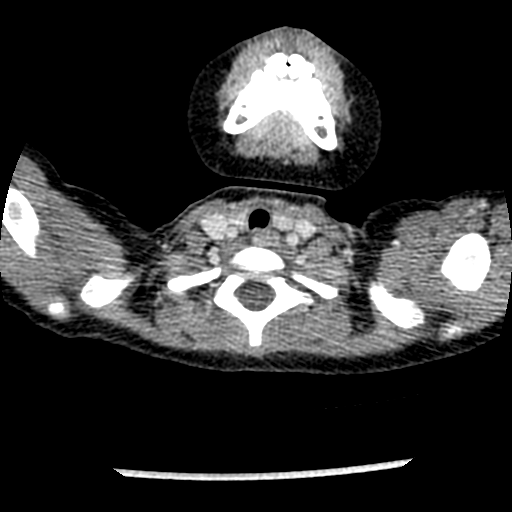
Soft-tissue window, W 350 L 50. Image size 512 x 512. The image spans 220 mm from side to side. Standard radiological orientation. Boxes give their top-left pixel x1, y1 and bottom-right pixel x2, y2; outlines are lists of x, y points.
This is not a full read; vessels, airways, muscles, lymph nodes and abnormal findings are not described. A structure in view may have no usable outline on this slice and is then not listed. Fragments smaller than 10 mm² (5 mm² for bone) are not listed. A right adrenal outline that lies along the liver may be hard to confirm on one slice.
Pediatric CT, axial slice, male, 4 years old, with intravenous and oral contrast.
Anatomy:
Vertebral canal: x1=234 y1=281 x2=275 y2=311
Esophagus: x1=252 y1=229 x2=279 y2=246
Bone: x1=3 y1=189 x2=38 y2=256; x1=49 y1=303 x2=63 y2=313; x1=81 y1=276 x2=129 y2=307; outline [218, 267, 220, 269, 219, 274, 207, 282, 192, 285, 180, 292, 175, 292, 168, 287, 168, 282, 173, 278, 179, 276, 193, 275]; outline [233, 274, 240, 275, 243, 281, 232, 294, 250, 311, 261, 311, 274, 300, 276, 296, 275, 290, 267, 281, 272, 277, 283, 278, 291, 288, 307, 294, 304, 297, 310, 298, 312, 301, 309, 303, 298, 303, 270, 319, 262, 328, 261, 342, 258, 345, 250, 345, 249, 332, 244, 323, 214, 301, 220, 286, 228, 276]; outline [275, 53, 286, 56, 298, 54, 314, 65, 311, 76, 321, 82, 321, 91, 329, 103, 334, 121, 336, 145, 332, 149, 324, 149, 311, 140, 286, 109, 276, 109, 264, 115, 256, 125, 240, 133, 234, 134, 224, 129, 230, 109, 249, 84, 252, 73, 256, 69, 262, 70]; x1=232 y1=247 x2=283 y2=273; x1=293 y1=274 x2=336 y2=298; outline [380, 285, 394, 298, 402, 298, 411, 301, 413, 303, 413, 307, 420, 311, 422, 321, 410, 327, 402, 327, 383, 315, 371, 298, 370, 292, 370, 289, 373, 286]; x1=441 y1=233 x2=490 y2=290; x1=448 y1=326 x2=458 y2=334
Body surface (skin): outline [282, 27, 305, 30, 346, 56, 366, 75, 379, 100, 382, 129, 377, 154, 362, 177, 332, 198, 331, 205, 337, 214, 356, 219, 389, 202, 440, 198, 472, 189, 491, 190, 509, 206, 510, 305, 498, 330, 488, 341, 452, 357, 370, 374, 214, 371, 149, 357, 109, 343, 53, 333, 32, 322, 1, 297, 1, 202, 19, 162, 26, 154, 40, 154, 66, 179, 103, 196, 139, 224, 164, 222, 206, 194, 215, 183, 213, 175, 196, 153, 187, 128, 187, 104, 198, 73, 229, 46, 255, 34]